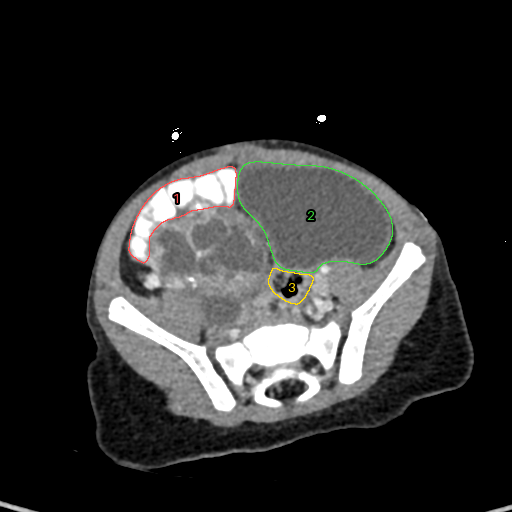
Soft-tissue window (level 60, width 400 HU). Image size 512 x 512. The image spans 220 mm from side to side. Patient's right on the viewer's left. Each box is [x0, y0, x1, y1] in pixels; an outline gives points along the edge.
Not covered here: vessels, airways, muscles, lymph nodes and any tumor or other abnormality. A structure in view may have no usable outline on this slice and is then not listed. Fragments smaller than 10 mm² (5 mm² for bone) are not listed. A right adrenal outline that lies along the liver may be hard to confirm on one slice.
Transverse CT slice, girl aged 2, with contrast.
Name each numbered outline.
1: small intestine
2: urinary bladder
3: large intestine
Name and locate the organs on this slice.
- Small intestine: outline 227,166 234,167 236,172 234,200 230,207 214,206 192,210 179,217 168,219 162,222 149,237 149,256 145,262 137,260 130,254 129,239 136,216 156,190 171,181 199,176
- Urinary bladder: outline 254,161 324,166 361,182 381,201 391,218 392,236 386,249 376,260 366,264 329,261 314,272 280,267 273,258 264,231 238,198 239,171 244,164
- Large intestine: [268, 268, 313, 304]
- Bones: outline 117,297 122,297 150,321 167,332 184,341 205,347 205,354 214,371 235,401 233,407 228,411 217,409 194,371 179,355 164,345 110,319 108,316 110,303; outline 332,321 339,327 340,335 333,362 327,369 309,353 301,355 295,361 272,366 254,362 245,370 238,385 228,377 216,358 217,348 241,343 247,335 262,326 291,323 310,330 323,328; outline 279,368 302,370 305,373 316,377 318,379 319,384 318,391 306,400 299,401 298,398 308,389 309,386 304,380 287,376 274,381 268,385 263,392 263,394 267,398 276,400 279,402 280,405 273,407 258,403 254,399 254,388 264,379 270,377; outline 407,242 416,245 425,260 392,293 375,315 364,347 360,377 350,384 342,383 339,380 341,356 348,337 352,312 381,285
- Skin surface: outline 266,138 304,142 339,154 377,175 423,214 442,244 463,309 473,347 470,373 457,387 424,399 395,419 376,427 333,431 269,450 214,457 162,469 139,470 120,465 111,460 98,443 87,385 93,349 87,319 87,294 101,239 125,200 151,175 173,160 213,146